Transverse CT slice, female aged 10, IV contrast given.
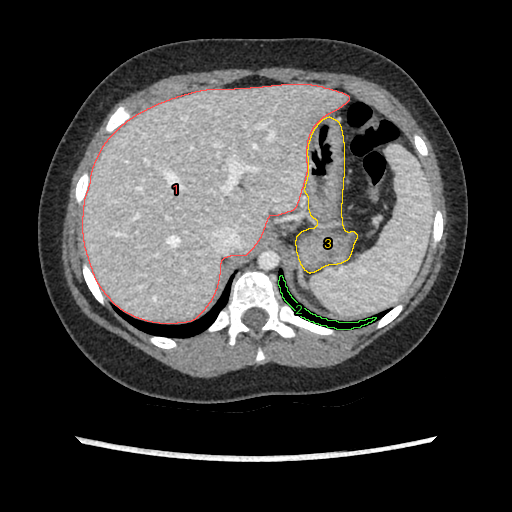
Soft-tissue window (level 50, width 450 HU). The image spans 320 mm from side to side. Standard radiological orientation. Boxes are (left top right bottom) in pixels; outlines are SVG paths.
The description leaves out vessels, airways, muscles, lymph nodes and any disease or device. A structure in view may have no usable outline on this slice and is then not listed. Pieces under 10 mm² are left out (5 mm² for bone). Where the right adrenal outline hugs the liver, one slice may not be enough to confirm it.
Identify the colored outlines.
1: liver
2: left lung
3: stomach
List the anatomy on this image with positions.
- Liver: outline M281 84L317 85L349 96L345 104L324 116L309 135L307 172L296 207L270 215L261 237L246 255H231L221 261L215 293L195 319L159 323L120 309L97 283L82 233L84 198L92 167L104 143L127 120L171 98L206 89Z
- Right lung: outline M226 288H228L227 300L219 310L211 324L202 331L190 335L188 337H169L166 335H155L152 333H147L133 325L126 317L141 322H146L148 324H159L162 326H180L182 324H191L205 316L214 307Z
- Spinal canal: (241 307 269 329)
- Left lung: outline M280 275H282L287 290L291 296L300 305L317 316L326 318L328 320H336L339 322H357L359 320H364L367 318H376L367 324L362 325L360 327H354L351 329H336L333 327H327L325 325H320L312 321H309L301 317L282 297L278 285Z
- Stomach: outline M329 116L339 122L344 142L342 224L346 231H354L357 238L347 260L309 273L300 264L295 240L301 231L317 224L310 215L308 197L304 191L308 175L307 149L314 128Z
- Left adrenal gland: (297 267 308 289)
- Spleen: outline M390 144H398L409 151L428 182L433 220L427 250L414 280L396 300L374 311L337 315L318 300L308 280L313 274L354 260L378 241L384 225L393 215L397 198L393 185L396 174L384 152Z
- Large intestine: outline M354 100H361L376 109L393 122L402 133L398 141L388 143L382 148L388 167L380 188V200L377 204L368 201L362 167L348 149L349 133L346 127L345 111Z
- Bones: (75 174 88 201); outline M84 266H86L92 273L100 289L103 298L102 303L94 296L86 283L83 274Z; outline M120 107L123 108L129 115V117L113 130L108 131L106 129V126L109 119Z; (151 337 175 348); outline M247 272H260L269 278L278 305V313L283 306H287L303 320L327 328L332 332L326 335L317 334L288 321L282 323L293 331L294 335L291 337H284L273 329L263 330L269 314L264 308L257 305H252L243 311L240 320L248 330L238 332L232 345L230 344L229 329L231 325L229 323L220 329L210 331L209 328L221 312L230 315L229 306L232 302L233 287L238 279Z; (256 351 264 360); (378 305 401 327); (414 136 427 155); (433 211 443 241)
- Skin surface: outline M205 38H323L365 47L392 61L416 84L451 136L461 161L467 193V229L461 263L445 304L430 329L407 354L383 371L358 383L323 393L268 395L207 404L167 401L138 393L106 374L80 349L58 316L40 265L38 212L44 180L62 137L89 95L121 64L158 46Z